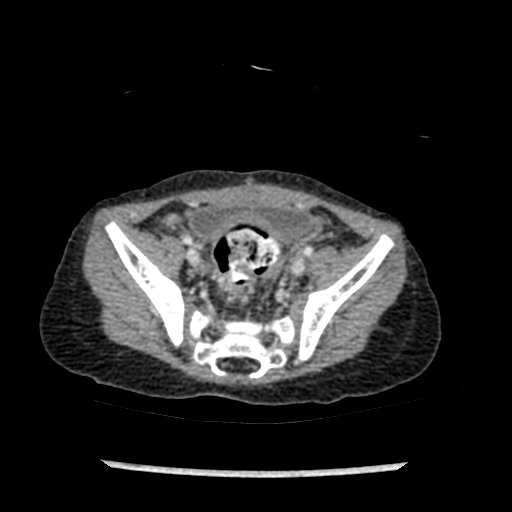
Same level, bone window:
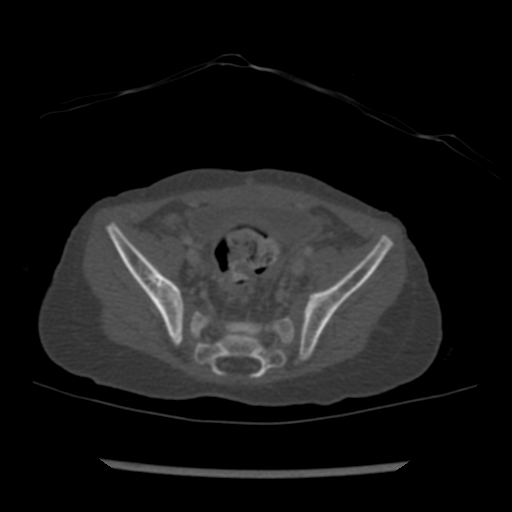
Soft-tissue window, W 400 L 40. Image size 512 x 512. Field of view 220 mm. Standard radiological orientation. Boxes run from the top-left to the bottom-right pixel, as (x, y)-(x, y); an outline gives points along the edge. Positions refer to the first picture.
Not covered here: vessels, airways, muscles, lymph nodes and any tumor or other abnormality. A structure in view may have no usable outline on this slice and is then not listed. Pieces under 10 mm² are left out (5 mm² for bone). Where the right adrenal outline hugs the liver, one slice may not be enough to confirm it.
Axial CT image, 2 y, boy, with intravenous and oral contrast.
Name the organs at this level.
Small intestine, urinary bladder and large intestine.
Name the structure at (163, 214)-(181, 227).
Small intestine.
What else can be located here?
- Urinary bladder: outline (240, 206) (272, 207) (298, 212) (308, 217) (310, 221) (309, 228) (299, 237) (287, 238) (281, 236) (266, 219) (246, 213) (233, 215) (221, 230) (213, 235) (200, 235) (193, 228) (192, 217) (196, 214) (219, 208)
- Large intestine: outline (237, 222) (252, 223) (271, 233) (279, 244) (280, 256) (256, 286) (252, 297) (245, 304) (231, 305) (222, 299) (214, 281) (210, 264) (210, 247) (217, 236)
- Bones: outline (112, 222) (164, 276) (179, 288) (184, 308) (182, 340) (179, 344) (176, 345) (172, 341) (159, 312) (122, 261) (106, 230) (106, 226); (190, 311)-(208, 337); outline (233, 322) (248, 322) (260, 326) (260, 329) (253, 336) (266, 351) (270, 349) (281, 350) (285, 356) (283, 364) (281, 366) (270, 367) (257, 378) (250, 377) (250, 375) (259, 370) (261, 363) (258, 359) (248, 355) (240, 354) (217, 357) (214, 364) (224, 373) (223, 375) (213, 372) (211, 365) (207, 361) (203, 363) (198, 362) (194, 357) (196, 344) (201, 342) (213, 345) (230, 332) (226, 325); (272, 317)-(294, 343); outline (382, 236) (386, 236) (391, 241) (384, 257) (367, 280) (333, 313) (322, 330) (311, 354) (306, 359) (300, 359) (299, 348) (303, 311) (309, 295) (328, 288) (343, 277) (366, 256)
- Skin surface: outline (200, 169) (282, 170) (302, 174) (395, 219) (425, 268) (439, 309) (439, 343) (425, 369) (409, 381) (374, 395) (327, 404) (265, 406) (217, 397) (164, 399) (145, 396) (98, 383) (56, 362) (41, 338) (40, 313) (66, 243) (78, 222) (93, 206) (109, 197)